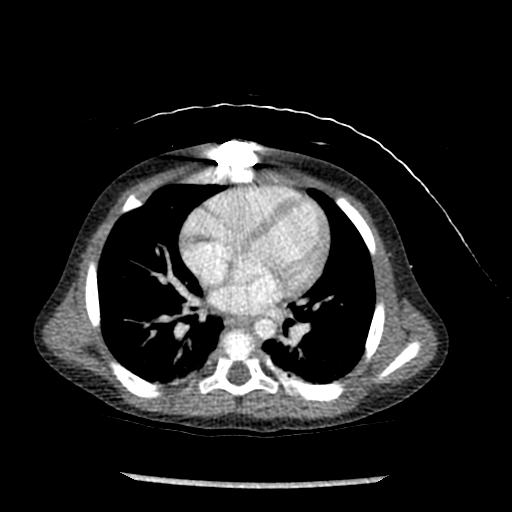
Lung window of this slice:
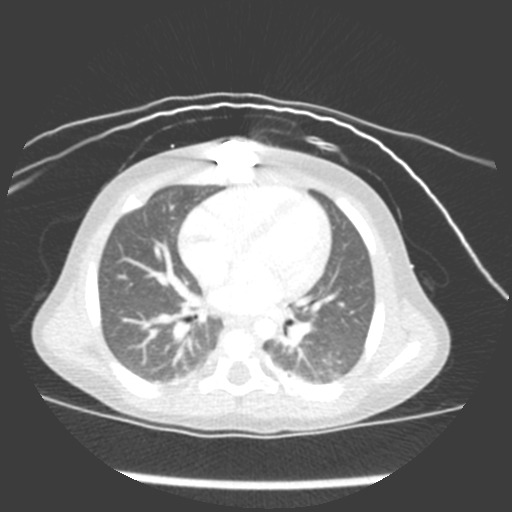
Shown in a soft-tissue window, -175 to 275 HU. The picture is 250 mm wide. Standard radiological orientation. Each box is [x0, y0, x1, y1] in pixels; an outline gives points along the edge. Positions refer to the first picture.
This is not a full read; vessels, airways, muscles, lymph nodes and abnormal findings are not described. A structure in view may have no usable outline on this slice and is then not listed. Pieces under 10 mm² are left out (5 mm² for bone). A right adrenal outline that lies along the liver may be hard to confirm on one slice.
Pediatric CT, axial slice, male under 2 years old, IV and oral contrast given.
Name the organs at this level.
Right lung, heart, spinal canal, esophagus and left lung.
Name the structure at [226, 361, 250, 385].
Spinal canal.
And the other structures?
Right lung: outline 174,184 222,188 187,214 177,234 179,256 201,292 192,292 187,283 174,274 170,254 164,245 159,244 165,258 165,270 151,270 149,273 162,285 171,286 183,301 178,312 161,313 142,321 142,326 148,329 153,324 173,325 171,332 179,344 175,361 185,347 191,347 190,333 196,326 204,324 208,318 220,319 222,326 215,346 193,368 168,380 149,380 122,364 104,339 98,268 106,241 118,220 141,207 160,188
Heart: outline 245,184 280,185 304,193 322,210 329,228 327,254 315,280 282,307 255,315 235,314 216,308 208,300 198,277 184,261 179,243 184,223 195,209 211,197
Esophagus: [231, 317, 254, 328]
Left lung: outline 311,190 330,197 356,228 368,250 375,284 375,303 363,353 349,372 327,383 311,382 285,371 262,348 269,339 294,346 309,329 304,322 291,321 294,318 291,305 297,304 320,276 330,245 328,220 309,194
Bones: [85, 264, 99, 325]; outline 112,364 119,365 135,376 155,386 155,390 158,393 157,395 152,397 142,397 131,392 118,379 114,372; [123, 195, 140, 210]; outline 238,331 251,338 249,345 253,346 246,358 250,360 257,359 263,374 277,383 277,389 273,393 263,388 256,388 243,394 233,394 222,388 214,388 202,393 199,385 202,381 215,373 219,359 230,358 226,351 225,338 230,333 with a hole 236,359 242,359 246,363 252,376 241,386 231,384 225,377 227,369; [228, 170, 251, 182]; outline 282,374 284,374 288,379 297,380 305,384 338,384 342,390 337,397 327,401 306,399 297,391 294,391 295,389 291,385 287,388 290,392 287,391 280,379; outline 340,198 343,198 354,208 366,223 374,239 375,249 373,252 369,249 357,227 338,204 337,201; outline 379,305 383,307 383,329 379,343 375,351 369,358 367,356 366,342 374,313; outline 414,342 418,344 416,354 388,374 380,376 384,370 410,344
Skin surface: outline 234,139 328,161 362,181 383,203 397,228 415,278 440,317 447,335 447,349 440,367 413,394 363,419 313,431 200,429 143,419 119,411 62,376 41,355 34,336 36,320 64,269 86,216 105,188 128,169 160,154